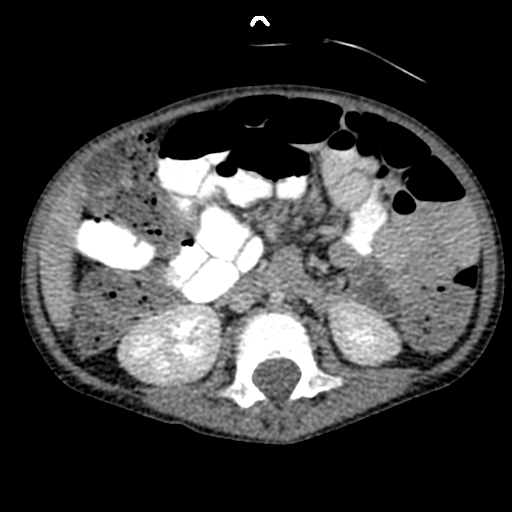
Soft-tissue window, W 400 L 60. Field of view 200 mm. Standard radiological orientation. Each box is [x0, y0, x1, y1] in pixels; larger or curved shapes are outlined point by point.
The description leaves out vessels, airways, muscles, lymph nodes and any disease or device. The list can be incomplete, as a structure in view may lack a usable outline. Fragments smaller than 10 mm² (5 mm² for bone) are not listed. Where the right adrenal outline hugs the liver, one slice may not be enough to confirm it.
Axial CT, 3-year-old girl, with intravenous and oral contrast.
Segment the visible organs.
Liver: outline 74,178 78,183 78,199 70,257 72,310 67,327 59,330 54,326 46,303 41,278 40,244 46,220 53,205. Gallbladder: outline 105,146 112,146 121,153 125,164 124,174 120,182 112,190 98,195 91,195 84,191 79,182 80,166 89,153. Small intestine at outline 86,215 105,217 139,236 153,249 154,254 151,260 139,269 119,270 96,263 83,256 76,249 76,239 80,224; outline 258,95 300,96 351,106 393,120 423,137 446,159 463,182 466,199 471,202 477,220 478,247 464,257 395,274 335,268 330,263 330,250 342,234 346,220 328,198 320,180 314,177 303,202 270,199 247,211 264,238 266,248 241,280 209,303 197,303 182,297 168,277 168,264 192,235 183,211 168,198 159,182 155,167 155,135 168,123 195,110. Large intestine at outline 151,129 151,163 155,182 163,197 178,212 187,231 166,261 166,282 174,299 134,321 102,351 85,356 78,349 71,324 76,273 85,265 108,272 136,273 148,268 155,255 155,248 139,233 119,219 94,210 86,200 109,194 123,182 130,169 130,160 121,147 122,142; outline 465,258 473,259 479,271 473,309 459,336 437,353 425,354 414,350 398,326 361,294 360,286 365,278 423,271. The right kidney is at outline 184,305 204,306 217,316 221,344 211,369 199,379 170,386 146,383 129,374 117,354 126,333 146,318. Left kidney at outline 341,302 361,304 386,320 401,341 400,353 385,363 372,366 359,365 346,358 336,345 328,325 329,310. Bones at outline 264,313 288,313 300,322 316,368 326,376 339,378 341,383 339,385 336,382 332,387 318,391 310,397 292,398 302,373 292,359 280,356 259,362 252,372 251,380 264,396 263,399 242,407 233,397 223,394 235,381 237,356 241,352 241,336 249,324 248,321. The skin surface is at outline 270,84 338,90 390,106 430,129 463,163 491,205 507,264 507,287 487,346 458,379 436,391 334,431 279,445 212,437 127,411 72,389 54,374 38,352 20,303 22,242 28,219 42,190 71,154 110,128 218,90.